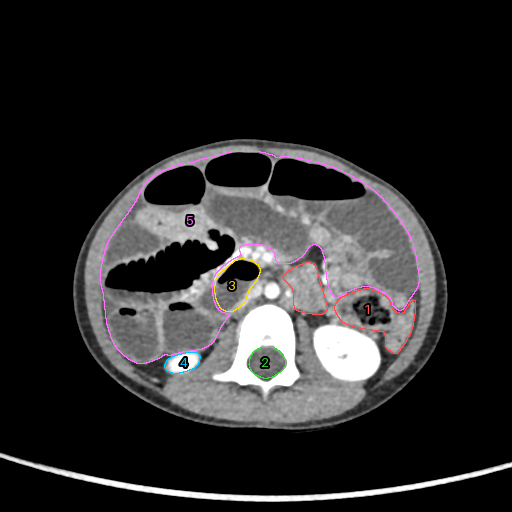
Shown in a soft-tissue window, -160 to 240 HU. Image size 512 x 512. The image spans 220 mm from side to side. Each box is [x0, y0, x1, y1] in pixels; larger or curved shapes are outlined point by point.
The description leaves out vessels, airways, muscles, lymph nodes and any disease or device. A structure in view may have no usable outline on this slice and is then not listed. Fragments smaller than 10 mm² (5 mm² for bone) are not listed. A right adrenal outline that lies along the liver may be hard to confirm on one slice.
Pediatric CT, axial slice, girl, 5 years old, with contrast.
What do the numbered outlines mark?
1: large intestine
2: spinal canal
3: duodenum
4: right kidney
5: small intestine
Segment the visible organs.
Spinal canal: [248, 347, 285, 378]. Duodenum: [214, 258, 260, 311]; 3.2 cm². Small intestine: outline 231,151 260,151 276,157 296,157 326,164 360,180 380,195 404,225 415,250 419,282 404,308 396,309 385,293 369,286 357,287 334,297 328,287 322,251 315,244 291,263 277,262 274,253 264,245 244,244 239,248 241,255 224,265 213,278 215,304 230,315 211,344 202,349 165,354 146,363 136,363 124,356 110,337 100,284 102,257 109,238 152,176 178,164; 72.9 cm². Large intestine at [282, 262, 327, 314]; outline 363,288 369,288 385,295 392,308 400,313 412,300 415,300 415,314 411,332 397,353 393,353 385,347 385,335 382,331 348,325 337,316 334,310 337,300 346,294; 8.5 cm². Right kidney: [164, 352, 200, 373]; 1.1 cm². Left kidney: outline 326,324 346,326 365,334 375,342 379,350 380,364 373,375 363,380 343,381 328,373 318,359 313,345 314,331; 5.6 cm². Bones at outline 266,305 281,308 291,320 295,342 294,364 298,377 290,385 276,384 266,392 258,384 242,385 233,380 215,379 216,374 226,372 232,366 238,346 239,330 244,318 253,309 with a hole 261,345 273,345 287,361 286,366 268,382 260,380 246,366 248,356. The skin surface is at outline 236,143 275,143 316,150 383,180 416,209 439,250 447,299 443,327 431,355 391,398 344,424 314,431 283,432 219,429 188,421 148,403 119,384 96,361 80,333 74,310 74,273 83,242 103,210 132,182 171,160 199,148.